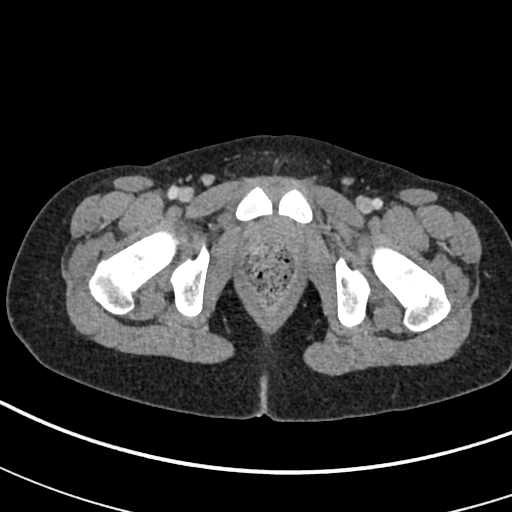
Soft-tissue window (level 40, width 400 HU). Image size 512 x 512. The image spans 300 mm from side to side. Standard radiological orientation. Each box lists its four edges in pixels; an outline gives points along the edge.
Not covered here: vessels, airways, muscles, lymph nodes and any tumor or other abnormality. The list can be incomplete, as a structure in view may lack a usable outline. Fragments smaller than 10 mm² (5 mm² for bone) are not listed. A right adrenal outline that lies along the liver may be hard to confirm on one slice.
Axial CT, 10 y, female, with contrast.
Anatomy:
- Right proximal femur: outline (158, 231) (170, 232) (175, 237) (177, 248) (173, 258) (131, 292) (134, 306) (130, 310) (120, 315) (108, 311) (94, 298) (88, 287) (97, 265) (100, 261) (107, 260)
- Rectum: outline (262, 229) (284, 232) (297, 243) (301, 252) (301, 267) (295, 288) (274, 318) (270, 318) (262, 310) (241, 270) (241, 253) (246, 238) (251, 233)
- Left proximal femur: outline (377, 247) (391, 248) (440, 282) (450, 305) (443, 319) (420, 331) (411, 331) (404, 324) (405, 307) (383, 283) (372, 266) (371, 254)
- Other bones: left=171, top=247, right=209, bottom=316; left=236, top=187, right=272, bottom=220; left=278, top=189, right=312, bottom=223; left=335, top=258, right=369, bottom=326
- Skin surface: outline (264, 134) (323, 140) (452, 184) (480, 199) (510, 232) (510, 374) (477, 391) (425, 407) (291, 425) (268, 419) (203, 419) (143, 407) (64, 378) (30, 354) (8, 320) (6, 287) (28, 228) (53, 195) (71, 181) (96, 170) (149, 164) (203, 146)